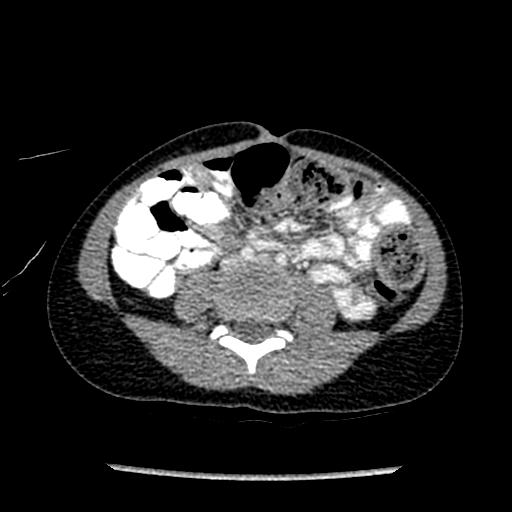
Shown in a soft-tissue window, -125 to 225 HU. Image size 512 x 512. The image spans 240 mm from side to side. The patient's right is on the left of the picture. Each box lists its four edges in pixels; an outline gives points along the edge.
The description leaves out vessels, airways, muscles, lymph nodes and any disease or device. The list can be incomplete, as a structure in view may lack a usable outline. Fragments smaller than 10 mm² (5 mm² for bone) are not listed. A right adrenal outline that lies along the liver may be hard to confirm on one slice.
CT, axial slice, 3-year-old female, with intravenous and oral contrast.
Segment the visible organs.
[{"structure": "small intestine", "location": ["outline (223, 150) (233, 151) (226, 169) (227, 176) (241, 211) (251, 219) (332, 206) (352, 190) (355, 173) (375, 178) (395, 193) (412, 220) (408, 223) (385, 223) (373, 236) (370, 266) (361, 280) (377, 307) (372, 318) (346, 320) (328, 291) (311, 283) (305, 276) (304, 268) (310, 263) (309, 259) (290, 261) (282, 251) (248, 245) (233, 246) (213, 265) (187, 277) (166, 299) (149, 297) (116, 275) (110, 262) (114, 227) (122, 207) (133, 192) (171, 164)"]},
{"structure": "large intestine", "location": ["outline (259, 141) (281, 142) (291, 150) (333, 166) (346, 175) (349, 181) (347, 190) (339, 198) (323, 205) (252, 215) (242, 205) (230, 170) (235, 152)", "outline (408, 225) (415, 231) (423, 247) (425, 270) (419, 283) (398, 304) (386, 307) (374, 298) (366, 284) (366, 279) (374, 266) (374, 243) (383, 228)"]},
{"structure": "bones", "location": ["outline (219, 326) (222, 326) (227, 330) (227, 332) (224, 334) (225, 336) (231, 336) (251, 345) (261, 343) (272, 337) (280, 338) (281, 336) (278, 335) (278, 332) (280, 330) (287, 332) (292, 338) (290, 340) (284, 338) (283, 339) (285, 344) (283, 347) (279, 349) (273, 349) (259, 357) (255, 363) (255, 371) (253, 373) (250, 373) (247, 362) (240, 355) (219, 342) (220, 338) (222, 337) (221, 335) (213, 339) (211, 337) (213, 331)"]},
{"structure": "skin surface", "location": ["outline (229, 121) (248, 122) (273, 135) (315, 129) (347, 138) (395, 168) (433, 206) (456, 253) (462, 287) (463, 323) (456, 357) (446, 375) (429, 392) (407, 403) (369, 411) (270, 414) (115, 397) (91, 385) (65, 360) (50, 330) (47, 291) (54, 260) (73, 224) (96, 195) (140, 157) (180, 134)"]}]